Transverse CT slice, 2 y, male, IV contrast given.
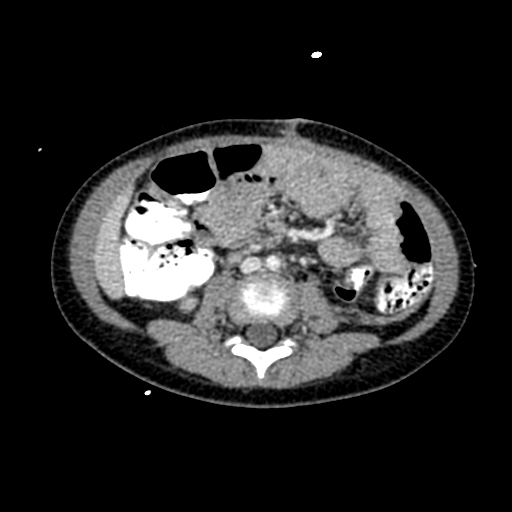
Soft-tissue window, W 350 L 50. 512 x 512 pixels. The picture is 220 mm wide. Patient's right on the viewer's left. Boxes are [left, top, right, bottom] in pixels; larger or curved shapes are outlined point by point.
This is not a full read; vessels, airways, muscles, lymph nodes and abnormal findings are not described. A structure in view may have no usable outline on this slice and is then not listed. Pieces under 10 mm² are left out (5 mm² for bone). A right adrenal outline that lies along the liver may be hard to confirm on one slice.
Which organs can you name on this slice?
Liver, large bowel, right kidney, small bowel and duodenum.
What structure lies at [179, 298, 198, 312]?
Right kidney.
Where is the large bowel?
Outline 234,142 259,144 262,153 258,162 252,169 232,173 202,201 193,203 188,209 195,242 215,252 213,273 195,289 169,300 147,301 130,297 124,286 119,245 130,204 151,167 167,155; [332, 264, 373, 303]; [375, 265, 433, 314]; area 28.6 cm².
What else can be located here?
Liver: outline 134,181 135,185 131,197 121,216 116,248 117,266 123,296 113,301 104,293 96,278 93,259 94,244 109,205 126,185; area 4.4 cm²
Small bowel: outline 263,142 283,143 341,160 373,170 396,182 414,198 423,215 432,237 433,261 413,265 400,274 378,271 365,260 343,267 327,265 320,259 316,244 335,235 362,240 366,235 363,223 344,211 312,219 290,198 278,193 265,203 265,212 287,226 276,245 270,248 251,245 227,249 199,243 190,217 192,206 203,202 232,175 252,171 262,158; area 32.7 cm²
Duodenum: [224, 250, 247, 267]
Bone: outline 235,337 238,337 240,339 241,344 251,346 258,351 262,352 274,347 282,346 286,340 289,340 293,344 289,346 291,352 288,355 273,361 265,369 263,376 259,377 256,367 247,358 240,355 236,355 232,352 231,350 235,344 227,344 229,340; [243, 284, 284, 314]
Body surface (skin): outline 256,118 309,119 357,134 394,154 421,174 457,215 469,241 474,263 470,308 461,329 449,345 411,375 370,393 319,404 285,408 219,405 172,393 138,379 91,348 64,319 52,288 51,253 62,214 80,186 114,157 162,134 211,120